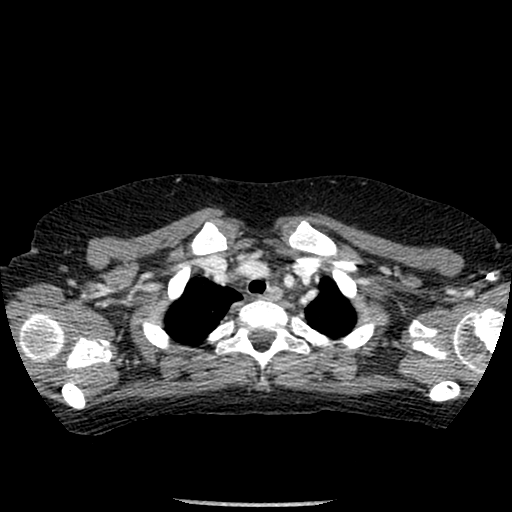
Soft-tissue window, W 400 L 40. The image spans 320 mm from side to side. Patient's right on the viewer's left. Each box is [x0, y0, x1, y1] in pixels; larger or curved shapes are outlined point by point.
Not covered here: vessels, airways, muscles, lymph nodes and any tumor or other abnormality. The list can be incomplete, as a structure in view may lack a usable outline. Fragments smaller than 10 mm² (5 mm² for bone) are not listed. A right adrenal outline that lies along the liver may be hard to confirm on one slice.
Axial CT, male aged 11, contrast-enhanced.
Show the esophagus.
At [264, 286, 284, 301].
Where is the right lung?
Outline 193,280 201,280 202,286 211,283 220,288 230,288 239,295 239,298 229,304 223,316 217,320 208,333 191,343 185,343 176,339 167,331 166,317 174,303 182,297 186,287; 11.0 cm².
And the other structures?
Spinal canal: [251, 331, 271, 346]
Left lung: [306, 280, 355, 336]; 6.8 cm²
Bones: [19, 314, 63, 358]; [62, 383, 84, 407]; [67, 338, 111, 368]; [144, 323, 166, 347]; outline 185,267 187,268 189,277 182,291 176,297 171,298 168,294 168,284; [192, 222, 226, 254]; [210, 322, 233, 340]; outline 259,300 270,302 283,309 287,320 284,325 278,322 275,325 283,328 294,338 304,339 301,335 295,333 292,327 292,319 297,318 322,335 325,341 319,345 308,341 309,350 306,353 280,349 263,364 249,353 241,351 222,352 218,348 219,342 233,338 241,328 247,330 246,336 255,351 263,353 271,347 278,333 274,329 266,327 252,327 240,316 242,308; [289, 221, 334, 255]; [334, 272, 356, 296]; [346, 324, 372, 348]; [410, 321, 435, 337]; outline 416,340 422,340 425,343 431,344 440,352 443,352 445,356 443,358 437,358 414,348 413,346; [430, 381, 459, 400]; [454, 309, 502, 365]
Skin surface: outline 170,174 200,174 250,182 323,175 370,178 453,206 509,242 510,299 499,334 479,380 454,416 444,425 433,427 339,411 294,415 187,414 153,417 99,435 82,435 69,429 44,399 22,360 1,297 1,266 29,245 39,220 57,206 135,180